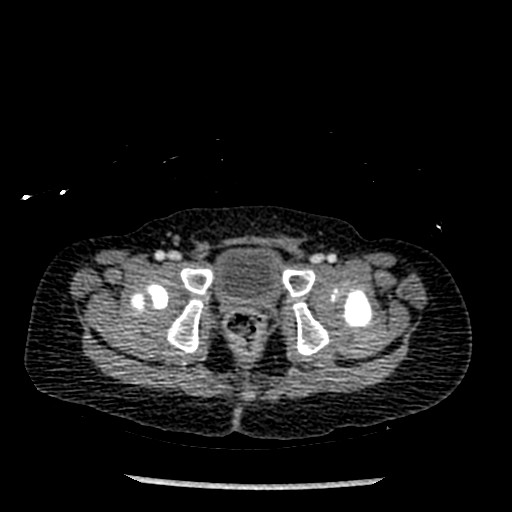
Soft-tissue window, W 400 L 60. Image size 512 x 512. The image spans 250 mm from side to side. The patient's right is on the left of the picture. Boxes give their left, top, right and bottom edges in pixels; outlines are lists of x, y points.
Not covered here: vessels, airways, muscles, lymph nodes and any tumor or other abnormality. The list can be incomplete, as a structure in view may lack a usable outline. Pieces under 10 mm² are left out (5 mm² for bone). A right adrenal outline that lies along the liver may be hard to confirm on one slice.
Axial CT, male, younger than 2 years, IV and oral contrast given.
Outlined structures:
- Head of the right femur: left=128, top=292, right=144, bottom=311; left=146, top=284, right=168, bottom=309
- Bladder: outline (232, 248) (262, 248) (277, 253) (281, 263) (281, 285) (278, 298) (272, 306) (224, 302) (216, 298) (214, 283) (216, 259) (223, 251)
- Rectum: left=220, top=306, right=268, bottom=369
- Head of the left femur: left=330, top=287, right=338, bottom=301; left=343, top=290, right=371, bottom=327
- Remaining bones: left=167, top=299, right=202, bottom=352; left=181, top=268, right=212, bottom=295; left=283, top=269, right=315, bottom=296; outline (299, 302) (303, 302) (306, 305) (311, 316) (327, 332) (329, 340) (318, 350) (308, 355) (300, 353) (297, 348) (298, 322) (293, 306) (294, 304)
- Body surface (skin): outline (218, 200) (261, 202) (330, 216) (366, 236) (402, 240) (436, 256) (457, 284) (471, 326) (471, 354) (459, 384) (439, 403) (412, 415) (377, 425) (285, 441) (242, 436) (201, 437) (162, 431) (45, 393) (28, 370) (25, 348) (36, 288) (53, 257) (79, 240) (128, 232) (178, 210)